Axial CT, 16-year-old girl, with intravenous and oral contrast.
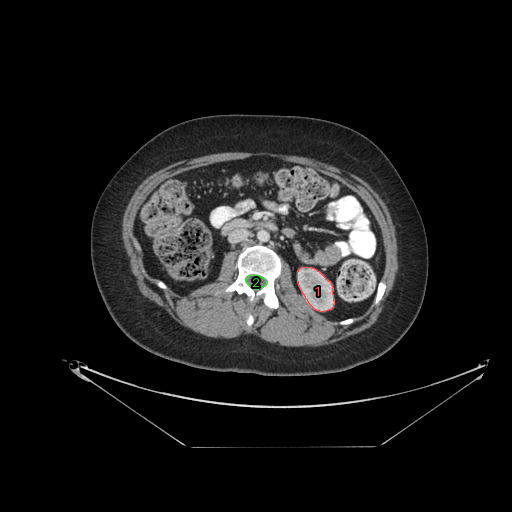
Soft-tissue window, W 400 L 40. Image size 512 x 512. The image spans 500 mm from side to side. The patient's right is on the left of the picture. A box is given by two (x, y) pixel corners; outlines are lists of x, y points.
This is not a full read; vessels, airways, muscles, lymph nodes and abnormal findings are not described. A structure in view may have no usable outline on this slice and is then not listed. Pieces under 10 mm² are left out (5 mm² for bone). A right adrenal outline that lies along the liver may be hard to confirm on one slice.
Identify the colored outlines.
1: left kidney
2: spinal canal
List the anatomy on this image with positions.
Large intestine: outline (171, 178) (184, 184) (185, 193) (192, 204) (191, 213) (182, 213) (181, 219) (199, 219) (212, 236) (213, 256) (208, 262) (207, 275) (202, 279) (186, 281) (171, 278) (153, 249) (154, 239) (144, 232) (145, 224) (140, 219) (143, 205) (161, 184); outline (237, 173) (241, 177) (242, 184) (239, 187) (234, 187) (232, 184) (232, 179); outline (258, 171) (262, 171) (268, 174) (268, 177) (260, 185) (255, 180) (255, 174); outline (296, 165) (304, 169) (308, 167) (315, 170) (320, 176) (326, 179) (330, 185) (337, 182) (339, 190) (336, 196) (332, 198) (327, 195) (322, 199) (319, 199) (314, 206) (306, 212) (300, 212) (297, 209) (294, 199) (290, 201) (279, 201) (277, 197) (280, 188) (274, 178) (275, 173) (280, 169) (290, 169); outline (351, 258) (357, 258) (365, 261) (372, 268) (376, 277) (374, 291) (365, 299) (357, 302) (345, 301) (340, 297) (336, 288) (336, 276) (338, 269) (344, 260)
Small intestine: outline (248, 198) (251, 198) (255, 202) (255, 208) (228, 219) (219, 227) (215, 227) (211, 223) (209, 215) (214, 208) (221, 205) (234, 206) (238, 202); outline (263, 200) (272, 200) (277, 204) (288, 204) (290, 207) (286, 214) (277, 213) (266, 208) (262, 204); outline (286, 227) (291, 228) (294, 231) (294, 235) (290, 238) (285, 236) (281, 232) (281, 229); outline (347, 195) (353, 195) (358, 200) (363, 213) (370, 222) (370, 230) (374, 234) (376, 242) (374, 254) (369, 259) (366, 259) (350, 253) (329, 266) (304, 263) (294, 251) (294, 242) (298, 242) (312, 258) (318, 249) (323, 250) (335, 241) (348, 239) (349, 229) (337, 227) (333, 220) (327, 220) (325, 217) (326, 205)
Duodenum: outline (236, 218) (241, 218) (249, 221) (273, 222) (277, 226) (277, 229) (269, 230) (264, 228) (255, 229) (250, 227) (236, 227) (225, 235) (223, 235) (221, 233) (221, 230) (224, 224)
Spinal canal: outline (249, 275) (258, 275) (264, 278) (266, 284) (258, 289) (252, 288) (246, 282) (246, 278)
Left kidney: outline (301, 267) (314, 268) (330, 281) (333, 288) (332, 293) (334, 300) (334, 304) (331, 309) (319, 311) (314, 309) (308, 303) (297, 281) (297, 271)
Bones: (159, 282)-(164, 287); outline (253, 246) (263, 246) (268, 248) (279, 259) (281, 265) (280, 272) (274, 279) (274, 293) (278, 302) (276, 308) (271, 308) (265, 304) (265, 294) (263, 292) (258, 294) (258, 292) (267, 285) (268, 281) (265, 277) (257, 273) (250, 273) (244, 278) (244, 281) (254, 292) (253, 297) (249, 296) (245, 292) (240, 294) (236, 290) (226, 291) (226, 289) (237, 279) (239, 273) (237, 263) (240, 255) (246, 248); (247, 316)-(253, 324); (341, 319)-(351, 323); (376, 284)-(384, 301)
Skin surface: outline (219, 114) (270, 114) (328, 120) (368, 138) (393, 165) (423, 223) (427, 240) (427, 281) (417, 316) (405, 334) (385, 353) (355, 367) (322, 375) (275, 377) (211, 371) (151, 353) (132, 341) (115, 323) (96, 284) (90, 255) (90, 231) (98, 200) (121, 166) (154, 136) (181, 122)